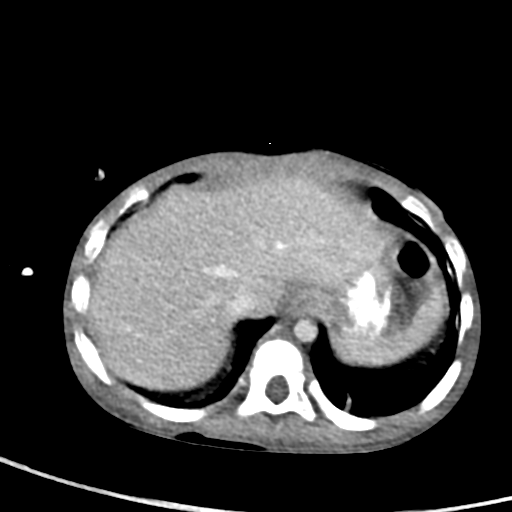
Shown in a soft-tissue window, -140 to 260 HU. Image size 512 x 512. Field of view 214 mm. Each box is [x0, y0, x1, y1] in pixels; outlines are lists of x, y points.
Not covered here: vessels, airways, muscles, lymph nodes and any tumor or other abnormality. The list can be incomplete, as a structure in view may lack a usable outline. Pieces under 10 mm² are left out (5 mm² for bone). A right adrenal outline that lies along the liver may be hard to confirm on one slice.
Transverse CT slice, girl, 4 years old, with contrast.
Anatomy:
- Spinal canal: [266, 375, 288, 402]
- Right lung: outline 266,320 269,320 271,323 269,327 255,341 249,354 249,357 243,369 235,378 233,385 222,397 217,397 216,392 219,387 228,377 234,374 233,364 238,339 242,327 247,323 262,322; 2.1 cm²
- Left lung: outline 452,316 456,337 451,362 427,393 404,409 385,415 357,415 353,411 354,403 350,392 345,391 341,407 335,405 324,392 314,372 312,350 323,333 329,354 338,368 339,378 347,386 353,382 366,381 385,386 407,380 424,366 437,360 436,357 448,337; outline 380,193 383,193 394,201 409,218 424,230 427,237 433,245 435,251 443,261 443,268 441,267 439,257 419,237 408,229 393,223 387,219 384,219 378,214 373,204 375,196; 9.9 cm²
- Esophagus: outline 293,282 314,284 322,290 323,300 315,315 306,317 288,317 280,311 279,303 282,294 285,288; 2.3 cm²
- Liver: outline 288,175 306,176 319,182 370,224 394,238 378,258 351,273 335,290 328,291 312,281 292,280 282,288 275,313 235,320 229,371 219,387 206,397 194,401 163,399 144,393 116,375 104,362 92,337 89,307 102,260 118,235 175,189 217,190; 69.9 cm²
- Spleen: outline 440,281 445,300 444,318 439,330 426,345 400,360 380,366 363,366 348,363 339,358 334,348 335,342 348,346 372,344 405,327 428,292; 6.0 cm²
- Stomach: outline 376,261 386,267 393,282 393,305 388,327 382,336 368,343 348,344 340,341 320,314 325,293 335,294 347,279; 7.6 cm²
- Large intestine: outline 404,234 411,235 427,250 433,259 435,267 431,280 418,295 410,291 403,283 396,273 391,261 392,249 398,239; 3.2 cm²
- Bones: [72, 276, 89, 311]; outline 76,332 79,334 82,333 96,349 110,383 106,383 102,380 86,363 75,342; [85, 221, 106, 260]; [120, 188, 147, 212]; outline 140,398 148,403 165,406 169,408 202,410 204,412 204,415 194,421 180,422 168,420 156,415 144,407; outline 277,339 289,342 301,356 301,372 304,377 302,390 315,415 311,420 292,410 275,414 262,410 245,416 238,413 238,409 250,389 250,371 256,352 267,341 with a hole 277,374 285,377 290,392 285,400 275,405 266,397 264,390 268,380; outline 313,380 317,382 322,394 336,408 357,418 372,420 375,423 374,426 365,430 347,430 337,426 327,417 318,401 310,391 309,386; [402, 196, 433, 227]; outline 457,361 460,364 460,370 452,386 445,396 437,404 430,409 422,411 421,410 423,401 441,381 449,368; [446, 239, 465, 284]; [460, 294, 473, 340]
- Skin surface: outline 235,149 274,155 309,149 351,154 375,163 419,188 438,206 444,220 453,229 474,274 480,304 479,350 473,373 460,398 441,419 418,436 400,445 359,453 271,452 249,443 190,436 163,437 120,422 100,407 77,380 64,343 62,300 70,260 87,225 114,195 147,174 192,157 197,152